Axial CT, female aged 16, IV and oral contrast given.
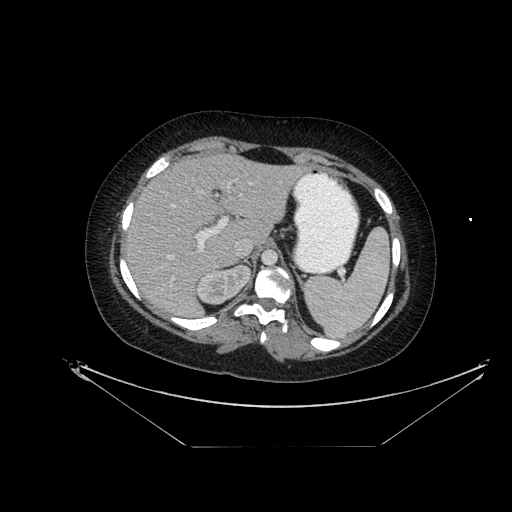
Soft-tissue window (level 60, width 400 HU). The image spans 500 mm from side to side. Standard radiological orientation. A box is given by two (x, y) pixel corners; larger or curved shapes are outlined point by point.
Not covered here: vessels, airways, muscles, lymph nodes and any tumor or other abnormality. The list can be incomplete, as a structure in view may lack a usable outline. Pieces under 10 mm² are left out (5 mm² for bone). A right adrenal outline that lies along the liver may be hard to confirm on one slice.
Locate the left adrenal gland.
Outline (290, 264) (294, 267) (295, 272) (301, 279) (303, 284) (303, 290).
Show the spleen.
Outline (377, 226) (385, 230) (389, 244) (388, 275) (381, 298) (362, 325) (339, 337) (328, 336) (308, 309) (304, 284) (309, 278) (318, 275) (345, 282) (353, 271) (370, 232).
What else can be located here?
Spinal canal: (261, 298)-(275, 311)
Liver: outline (218, 154) (235, 154) (269, 165) (313, 165) (291, 186) (283, 218) (273, 225) (261, 242) (240, 260) (208, 270) (198, 278) (194, 293) (203, 315) (173, 315) (151, 305) (134, 281) (126, 258) (130, 222) (142, 190) (153, 177) (181, 160)
Stomach: outline (311, 170) (326, 172) (340, 180) (359, 208) (357, 231) (347, 260) (331, 271) (319, 273) (301, 270) (291, 255) (297, 234) (293, 220) (296, 202) (291, 191) (295, 183)
Right kidney: (196, 265)-(251, 304)
Skeleton: outline (122, 260) (125, 262) (128, 268) (139, 297) (137, 297) (131, 291) (122, 277) (122, 273) (120, 270) (120, 263); (122, 203)-(133, 228); outline (161, 158) (163, 158) (168, 164) (156, 174) (148, 177) (147, 173) (150, 168); (172, 317)-(216, 330); outline (255, 303) (261, 306) (267, 312) (271, 311) (274, 308) (276, 310) (283, 310) (284, 320) (282, 322) (273, 319) (264, 324) (261, 323) (258, 317) (253, 313) (243, 313) (235, 315) (234, 313) (240, 306) (251, 306); outline (262, 270) (270, 271) (267, 277) (273, 281) (276, 286) (284, 293) (287, 290) (289, 291) (289, 296) (285, 301) (279, 302) (272, 297) (258, 296) (255, 289) (256, 279) (258, 274); (260, 332)-(266, 341); (279, 269)-(287, 277); (282, 325)-(286, 331); (311, 337)-(339, 351); outline (389, 294) (392, 295) (389, 307) (381, 318) (372, 325) (376, 313); outline (377, 189) (380, 190) (389, 200) (392, 209) (391, 212) (389, 213) (385, 211) (376, 199) (375, 191); (392, 238)-(400, 265)
Outer skin contour: outline (202, 110) (336, 120) (374, 138) (403, 167) (419, 191) (431, 219) (436, 267) (433, 295) (425, 319) (412, 341) (399, 354) (380, 365) (340, 377) (309, 383) (266, 383) (170, 363) (128, 345) (108, 327) (92, 296) (84, 258) (86, 225) (92, 202) (114, 165) (141, 138) (173, 118)